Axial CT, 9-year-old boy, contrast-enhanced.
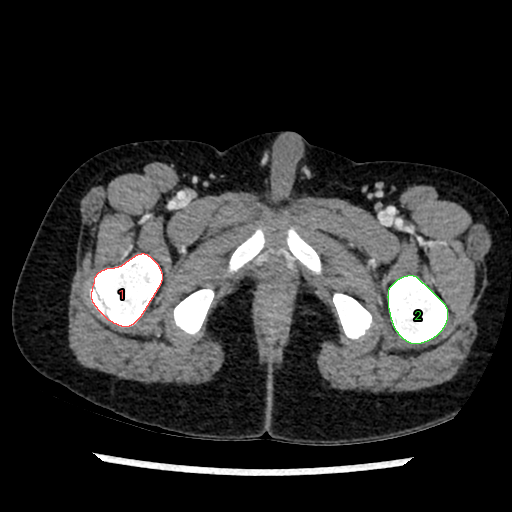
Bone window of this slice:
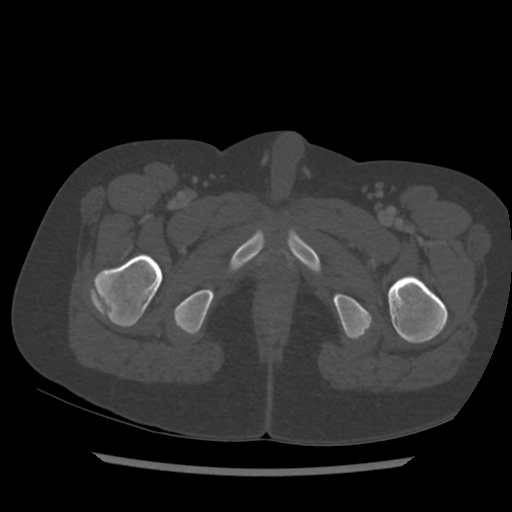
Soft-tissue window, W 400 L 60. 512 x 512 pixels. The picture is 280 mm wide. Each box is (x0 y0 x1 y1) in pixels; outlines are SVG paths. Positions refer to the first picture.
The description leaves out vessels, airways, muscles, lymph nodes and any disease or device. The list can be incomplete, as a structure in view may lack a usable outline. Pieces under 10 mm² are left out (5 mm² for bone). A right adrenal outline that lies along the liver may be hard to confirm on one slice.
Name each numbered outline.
1: right proximal femur
2: left proximal femur
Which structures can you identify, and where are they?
| Organ or tissue | Where |
|---|---|
| Right proximal femur | outline M141 253L147 254L158 264L162 280L141 316L133 324L121 326L108 320L92 302L91 291L94 277L101 270L120 266Z |
| Left proximal femur | outline M407 275L416 276L447 308V320L442 330L433 338L421 343H410L398 334L393 326L388 308L389 287L397 279Z |
| Other bones | (174 289 214 334); outline M257 230H260L263 234L264 243L262 248L257 254L240 267L235 270H230V260L234 252Z; outline M291 229L317 254L320 263V269L318 272L310 269L301 262L290 250L287 239L288 232Z; (333 293 371 338) |
| Skin surface | outline M270 132H291L359 161L414 162L460 172L488 188L509 213L510 298L479 379L460 408L446 421L400 437L350 445H302L267 438L242 441L191 438L131 421L82 399L37 371L21 352L12 325V305L18 278L46 211L79 166L100 152L133 142L190 140L224 147Z |